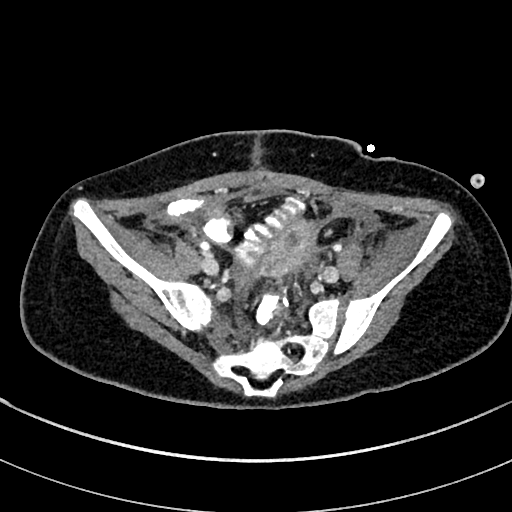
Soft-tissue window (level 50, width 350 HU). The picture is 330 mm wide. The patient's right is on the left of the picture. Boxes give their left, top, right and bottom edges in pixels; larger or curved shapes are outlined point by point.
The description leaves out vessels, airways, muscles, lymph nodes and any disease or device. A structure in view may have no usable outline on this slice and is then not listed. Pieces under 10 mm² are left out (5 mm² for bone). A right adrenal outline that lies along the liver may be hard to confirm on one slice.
CT, axial slice, 13 y, boy, contrast given.
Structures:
The small bowel is at outline (182, 199) (203, 200) (205, 203) (186, 213) (179, 215) (169, 214) (167, 212) (169, 204) (176, 200); outline (234, 210) (239, 210) (243, 214) (243, 226) (241, 227) (236, 225) (234, 227) (233, 235) (227, 243) (218, 243) (211, 239) (204, 231) (202, 226) (207, 221) (213, 218) (221, 216) (230, 216); outline (289, 196) (297, 198) (304, 204) (304, 212) (269, 239) (266, 253) (261, 256) (253, 266) (246, 266) (234, 252) (235, 247) (244, 239) (243, 236) (246, 229) (252, 224) (263, 224) (265, 222) (264, 218) (277, 209) (284, 199); area 13.6 cm². Rectum: outline (276, 287) (284, 287) (287, 291) (287, 311) (279, 322) (274, 326) (268, 328) (260, 325) (257, 322) (256, 312) (264, 295) (268, 291); area 4.2 cm². Bone: outline (78, 201) (86, 202) (118, 245) (151, 274) (163, 281) (182, 282) (196, 286) (209, 301) (209, 320) (196, 329) (189, 329) (182, 325) (166, 308) (156, 292) (144, 280) (119, 262) (74, 213) (74, 207); outline (326, 300) (335, 300) (338, 303) (335, 326) (332, 333) (324, 339) (327, 344) (325, 352) (310, 372) (287, 373) (279, 367) (260, 379) (245, 365) (232, 365) (230, 370) (236, 376) (245, 378) (253, 390) (268, 390) (278, 380) (281, 382) (273, 395) (248, 395) (238, 381) (221, 375) (216, 369) (216, 362) (223, 356) (246, 354) (260, 342) (276, 344) (288, 335) (310, 336) (313, 332) (310, 310) (315, 304) with a hole (290, 340) (299, 342) (306, 348) (303, 360) (296, 364) (285, 357) (279, 349); outline (441, 214) (446, 215) (450, 221) (449, 227) (441, 239) (382, 298) (371, 321) (361, 336) (348, 348) (337, 353) (335, 348) (346, 321) (346, 311) (350, 303) (353, 300) (372, 296) (405, 270) (418, 254) (434, 222). The body surface (skin) is at outline (264, 129) (288, 129) (348, 139) (357, 143) (365, 156) (376, 158) (382, 155) (417, 163) (447, 175) (467, 189) (486, 212) (510, 253) (510, 323) (480, 354) (429, 379) (339, 403) (283, 410) (213, 409) (154, 399) (70, 371) (45, 356) (29, 341) (20, 317) (24, 270) (46, 217) (69, 188) (90, 176) (185, 140) (218, 132).